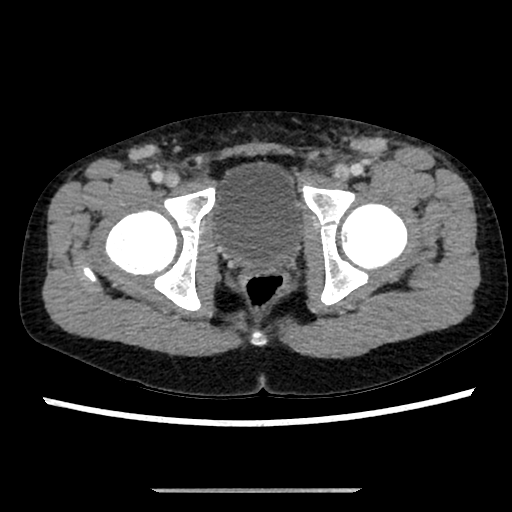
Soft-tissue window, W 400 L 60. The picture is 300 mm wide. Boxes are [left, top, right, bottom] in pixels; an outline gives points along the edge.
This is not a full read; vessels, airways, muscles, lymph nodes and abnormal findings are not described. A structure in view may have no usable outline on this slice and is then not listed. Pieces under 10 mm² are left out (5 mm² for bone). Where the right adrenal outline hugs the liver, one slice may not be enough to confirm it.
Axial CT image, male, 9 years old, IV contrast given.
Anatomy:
Upper right femur: [83, 267, 95, 281]; outline 144,210 158,212 167,219 175,233 176,250 170,263 160,271 136,275 112,261 105,251 105,244 110,230 119,221 133,212
Bladder: outline 251,162 280,165 295,186 301,236 294,256 280,266 255,267 238,263 225,253 218,238 215,214 222,178 228,170
Rectum: outline 247,268 286,269 291,275 291,289 283,297 265,309 255,312 252,311 240,293 238,287 238,277 241,272
Upper left femur: outline 373,203 388,206 399,216 407,230 407,242 401,254 391,263 376,269 366,269 356,264 344,253 340,236 346,218 359,206
Remaining bones: outline 210,187 215,192 214,204 200,220 194,272 195,291 200,306 196,310 187,310 154,286 156,278 169,271 180,256 183,247 181,231 193,230 189,226 180,228 164,206 164,202 169,198; [252, 333, 263, 344]; outline 306,185 323,189 339,189 354,195 353,201 336,225 335,244 340,258 367,274 368,277 364,284 335,303 328,305 321,300 325,285 325,264 320,232 322,225 304,199 303,187
Body surface (skin): outline 243,110 304,112 374,124 437,146 466,166 493,206 510,269 510,296 493,329 469,347 395,383 360,393 317,398 257,394 237,399 199,399 170,395 110,377 39,344 22,321 18,291 26,228 46,186 77,160 142,132 195,116